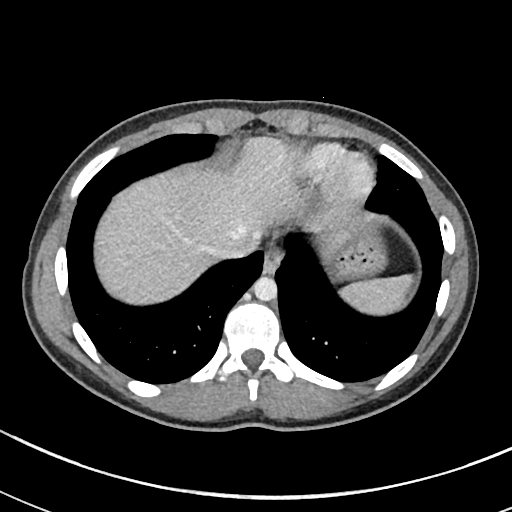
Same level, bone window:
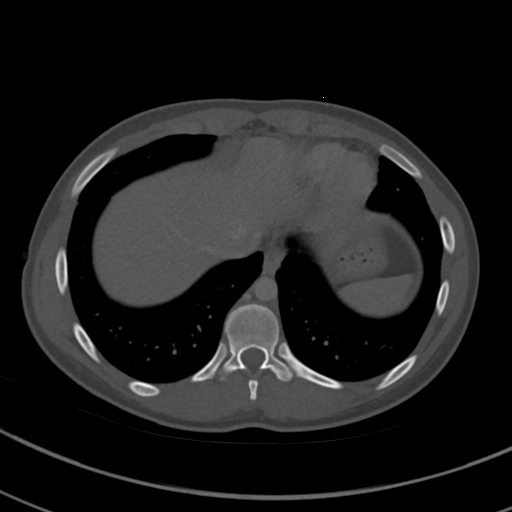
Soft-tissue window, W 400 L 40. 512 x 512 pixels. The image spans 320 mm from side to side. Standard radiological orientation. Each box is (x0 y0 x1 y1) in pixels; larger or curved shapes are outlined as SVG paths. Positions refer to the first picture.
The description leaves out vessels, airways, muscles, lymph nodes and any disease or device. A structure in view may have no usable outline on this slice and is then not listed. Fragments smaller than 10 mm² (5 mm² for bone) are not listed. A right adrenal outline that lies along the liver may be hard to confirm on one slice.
Axial CT, 12-year-old girl, contrast given.
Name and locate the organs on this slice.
| Label | Position |
|---|---|
| Right lung | outline M175 134H210L216 139L211 152L204 157L180 161L138 177L109 198L95 222L91 237V264L105 295L130 308H149L181 296L211 268L227 260L247 258L255 252L262 253L263 260L259 274L225 314L221 336L209 360L182 379L151 383L113 365L82 326L70 294L66 246L78 197L86 185L113 160Z; 71.1 cm² |
| Liver | outline M257 136H275L290 144L292 152L287 167L303 194L317 209L329 213L361 209L374 213L376 217L346 239L330 256L327 266L313 241L301 228L284 226L270 232L248 254L239 258L225 257L212 263L170 299L150 305H131L114 298L98 276L93 251L96 227L109 203L134 182L172 168L195 163L229 168L236 162L242 144Z; 93.6 cm² |
| Spinal canal | (242 349 263 368) |
| Esophagus | (262 247 283 276); 1.7 cm² |
| Left lung | outline M381 156L416 182L437 223L443 247L439 288L433 312L417 344L405 358L367 379L341 381L309 367L292 352L282 328L276 271L288 253L287 238L294 236L313 257L335 295L354 312L368 318H389L400 314L412 303L424 276L420 250L397 219L389 213L367 207V200L378 183V159Z; 61.1 cm² |
| Heart | outline M326 139L357 142L368 151L373 160V187L361 204L350 209L330 210L316 205L292 170V159L303 145Z; 18.7 cm² |
| Stomach | (329 223 389 285); 9.7 cm² |
| Spleen | (338 274 413 315); 8.5 cm² |
| Bones | (54 248 67 294); outline M113 148H117L113 156L90 178L76 195L72 196V187L81 171L94 158Z; outline M75 323H77L83 329L93 344L96 355L99 360L98 362L95 361L84 350L76 339L73 332V325Z; (128 381 159 396); outline M221 342L225 345L227 353L219 364L213 376L200 382H193L191 378L212 359Z; outline M246 304L265 306L275 316L278 324V341L273 355L277 359L288 364L278 353L280 344L285 342L298 361L311 370L340 383L342 387L339 389L324 387L298 377L294 372L288 381H282L269 368L261 370L259 368L264 360V353L255 347L244 350L240 356L245 369L224 373L223 365L231 355L224 330L226 321L233 310Z; (248 379 258 400); outline M413 355H416V359L411 368L405 374L388 386L381 389H376L377 386L392 369Z; outline M382 144H385L393 148L405 156L420 171L421 177H416L410 174L389 157L382 153L380 151V147Z; (436 280 449 315); (439 216 455 253) |
| Skin surface | outline M216 98L311 100L368 114L395 129L417 147L461 198L477 241L479 276L475 301L465 331L451 356L427 383L408 398L369 417L321 429H180L140 417L95 395L57 366L37 342L24 312L22 277L36 222L62 174L88 145L127 118L160 106Z |